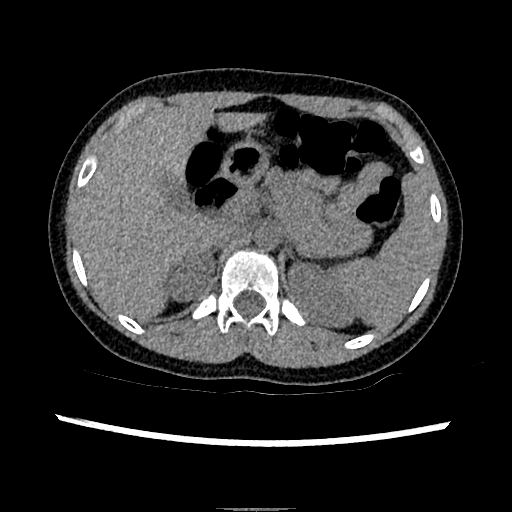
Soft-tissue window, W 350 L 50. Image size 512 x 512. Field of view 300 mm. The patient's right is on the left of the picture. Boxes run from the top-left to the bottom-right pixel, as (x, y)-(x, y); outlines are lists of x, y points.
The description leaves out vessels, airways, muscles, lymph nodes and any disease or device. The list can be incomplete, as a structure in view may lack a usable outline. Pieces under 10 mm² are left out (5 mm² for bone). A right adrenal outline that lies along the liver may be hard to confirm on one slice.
Axial CT, girl, 9 years old.
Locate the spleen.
Outline (408, 172) (417, 176) (429, 201) (432, 240) (427, 264) (403, 311) (389, 323) (368, 325) (362, 322) (352, 297) (328, 268) (378, 255) (404, 217) (403, 177).
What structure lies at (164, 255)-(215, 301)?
Right kidney.
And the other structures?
- Liver: outline (165, 107) (268, 115) (236, 131) (226, 131) (210, 124) (190, 147) (181, 172) (171, 167) (159, 167) (155, 171) (154, 184) (166, 204) (178, 212) (191, 211) (204, 222) (227, 230) (227, 233) (213, 246) (181, 261) (170, 271) (163, 286) (165, 306) (160, 312) (152, 316) (134, 316) (109, 304) (92, 287) (80, 254) (79, 217) (88, 184) (113, 143) (140, 119)
- Gallbladder: (156, 168)-(190, 210)
- Large intestine: (185, 127)-(223, 186); outline (287, 107) (300, 113) (322, 114) (333, 120) (374, 120) (385, 129) (392, 153) (386, 158) (362, 154) (359, 156) (362, 167) (358, 173) (334, 177) (322, 175) (305, 166) (285, 167) (278, 158) (277, 150) (280, 144) (288, 140) (274, 132) (272, 116) (276, 110); (354, 175)-(402, 227)
- Duodenum: (192, 174)-(239, 226)
- Right adrenal gland: (208, 244)-(222, 253)
- Stomach: (222, 140)-(267, 185)
- Pancreas: outline (245, 187) (253, 187) (257, 189) (265, 197) (265, 201) (251, 200) (246, 204) (245, 210) (252, 220) (250, 225) (230, 228) (226, 227) (224, 224) (224, 215) (226, 210) (241, 190)
- Spinal canal: (233, 291)-(264, 316)
- Small intestine: outline (370, 161) (383, 162) (393, 171) (384, 174) (377, 187) (367, 192) (353, 209) (355, 219) (372, 230) (367, 248) (346, 256) (308, 256) (298, 252) (288, 240) (272, 207) (264, 179) (266, 171) (274, 165) (284, 171) (305, 168) (321, 177) (344, 181) (356, 178)
- Left adrenal gland: (285, 251)-(298, 260)
- Left kidney: outline (299, 262) (316, 264) (344, 289) (356, 311) (355, 319) (350, 324) (343, 327) (329, 327) (312, 319) (303, 311) (294, 298) (289, 285) (289, 270)
- Bones: (73, 251)-(86, 284); (78, 159)-(95, 186); (118, 315)-(142, 333); outline (210, 296) (213, 296) (215, 299) (215, 309) (207, 315) (195, 318) (193, 316) (194, 312) (200, 304); outline (238, 252) (253, 252) (266, 256) (275, 267) (277, 272) (276, 297) (279, 309) (277, 328) (272, 334) (260, 322) (248, 325) (265, 308) (266, 300) (255, 289) (245, 287) (232, 300) (232, 305) (241, 316) (242, 321) (232, 321) (226, 331) (220, 329) (217, 319) (220, 312) (218, 300) (222, 294) (222, 275) (228, 260); outline (284, 301) (289, 302) (296, 308) (304, 322) (302, 325) (299, 325) (291, 321) (285, 315) (282, 311) (282, 305); (345, 334)-(372, 348); (409, 279)-(429, 310); (410, 147)-(423, 162); (430, 195)-(441, 221)
- Skin surface: outline (209, 68) (301, 72) (368, 84) (405, 102) (431, 134) (451, 172) (459, 196) (463, 225) (459, 266) (449, 296) (432, 326) (412, 349) (389, 367) (362, 379) (322, 387) (291, 387) (232, 379) (188, 379) (137, 365) (115, 355) (88, 331) (68, 305) (50, 255) (48, 215) (56, 177) (70, 146) (101, 107) (128, 86) (161, 74)